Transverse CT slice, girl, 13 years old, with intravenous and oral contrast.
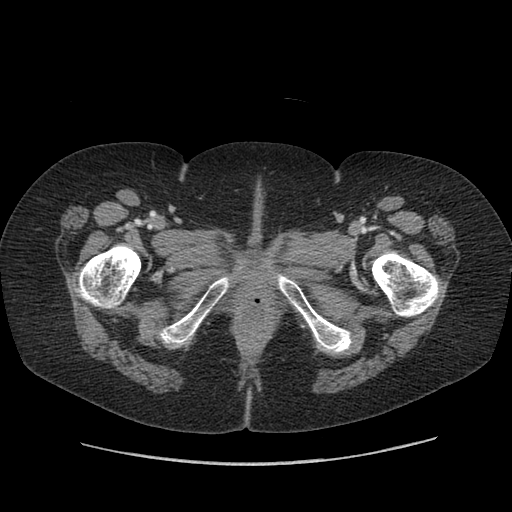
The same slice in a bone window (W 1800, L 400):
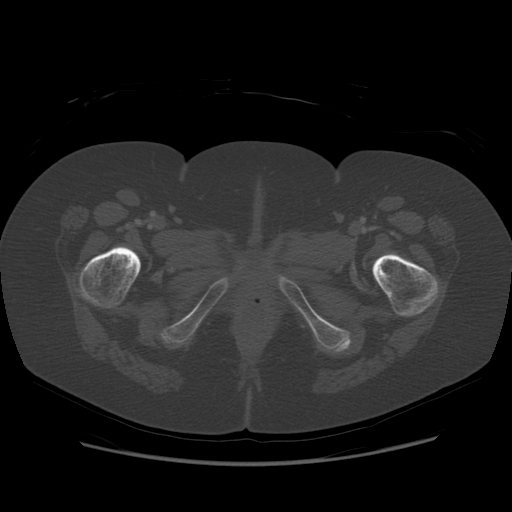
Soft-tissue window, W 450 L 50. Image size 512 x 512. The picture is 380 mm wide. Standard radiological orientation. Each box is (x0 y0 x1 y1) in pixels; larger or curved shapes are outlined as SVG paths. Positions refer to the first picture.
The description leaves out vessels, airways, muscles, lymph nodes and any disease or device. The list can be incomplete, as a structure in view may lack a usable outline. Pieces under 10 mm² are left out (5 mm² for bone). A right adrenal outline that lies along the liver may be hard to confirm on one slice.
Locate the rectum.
Outline M254 282L267 286L273 292L275 297V315L271 324L266 327L250 328L243 326L238 322L234 314V299L238 290L245 284Z.
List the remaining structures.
- Upper right femur: outline M115 247H126L132 250L139 258V271L123 300L118 305L110 308L92 305L85 301L78 292L80 273L93 257Z
- Upper left femur: outline M387 254L398 255L405 260L411 261L427 270L435 278V298L422 312L413 316L397 314L392 308L387 295L374 279L372 274L374 262L379 257Z
- Remaining bones: outline M222 278L226 279L227 289L215 300L212 308L204 315L190 337L180 342L172 341L169 339L166 341L161 335L164 330L186 316L205 295L207 289Z; outline M280 276L293 282L299 288L311 308L319 316L349 333L348 335L350 343L345 349L336 351L335 348H327L318 341L303 314L288 300L281 289L279 283Z
- Body surface (skin): outline M119 142L160 144L188 158L234 142L279 143L313 152L334 164L335 168L336 164L358 152L385 151L426 158L455 170L479 190L510 233V292L489 357L469 375L385 413L339 427L289 434L232 431L208 435L150 427L103 409L43 379L24 362L2 297L1 231L26 191L51 166L84 148Z